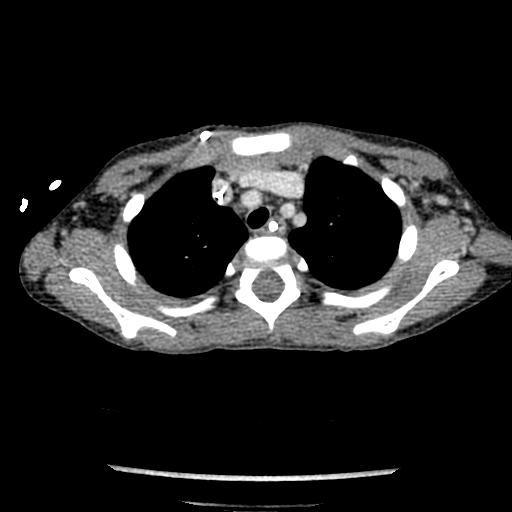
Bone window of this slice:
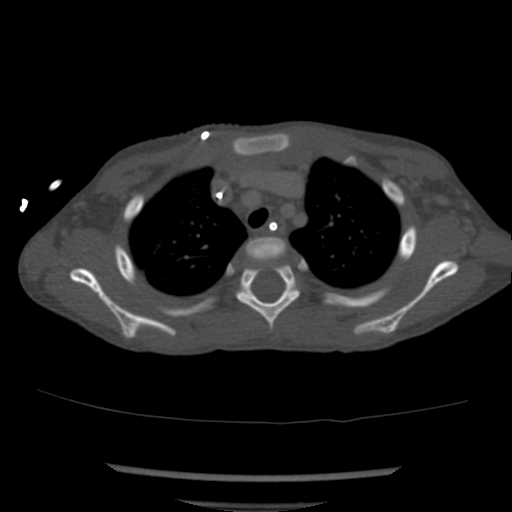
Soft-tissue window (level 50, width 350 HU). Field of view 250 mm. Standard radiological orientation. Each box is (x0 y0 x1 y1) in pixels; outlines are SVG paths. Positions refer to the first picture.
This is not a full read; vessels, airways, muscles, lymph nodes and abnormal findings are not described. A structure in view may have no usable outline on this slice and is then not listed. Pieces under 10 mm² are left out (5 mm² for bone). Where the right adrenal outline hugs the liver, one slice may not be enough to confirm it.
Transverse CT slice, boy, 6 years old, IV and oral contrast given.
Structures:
Right lung at outline M207 166L213 170L209 182L211 199L218 206L228 208L240 220L247 236L228 261L223 274L211 286L193 295L165 293L152 286L134 262L128 242L130 226L145 204L173 178Z. The vertebral canal is at (252 270 283 301). Esophagus: (265 217 282 234). The left lung is at outline M323 157L364 174L381 189L399 214V241L391 263L374 281L358 287H335L319 279L288 238L308 222L304 208L308 174L315 161Z. Bone: outline M80 267L89 270L96 277L105 294L120 307L133 314L149 317L161 322L172 328L175 331V334L172 336L158 328L143 325L136 330L133 337L127 338L122 333L121 326L115 315L98 297V295L86 285L74 282L70 278V272L73 269Z; (114 246 134 282); (123 195 143 220); (166 299 211 315); (226 265 233 274); (233 133 289 155); outline M286 264L291 268L294 275L296 282L295 288L299 291V295L277 315L273 322V326L270 327L266 319L248 305L242 303L236 297V293L241 289L240 278L243 271L246 268L256 269L258 272L251 283V291L262 302L275 301L285 289V282L275 268Z; (246 237 285 260); (299 260 306 269); outline M378 291H382V295L376 301L367 306L350 307L341 304L328 303L326 301L328 297L327 294L330 293H335L351 298H359Z; (344 156 356 164); outline M443 260L454 261L458 265V270L453 275L434 285L403 315L393 331L384 333L372 330L358 334L354 332L353 329L357 325L393 313L411 301L423 289L430 273L435 266Z; (382 179 405 204); (399 226 416 259). Body surface (skin) at outline M280 122H318L387 134L417 142L436 152L487 215L510 232V284L428 331L366 351L229 349L189 355L136 351L95 335L30 296L20 277V260L26 245L113 156L141 142L202 126H254Z.